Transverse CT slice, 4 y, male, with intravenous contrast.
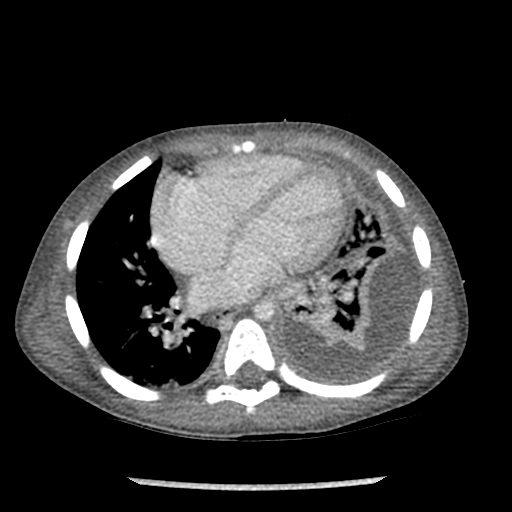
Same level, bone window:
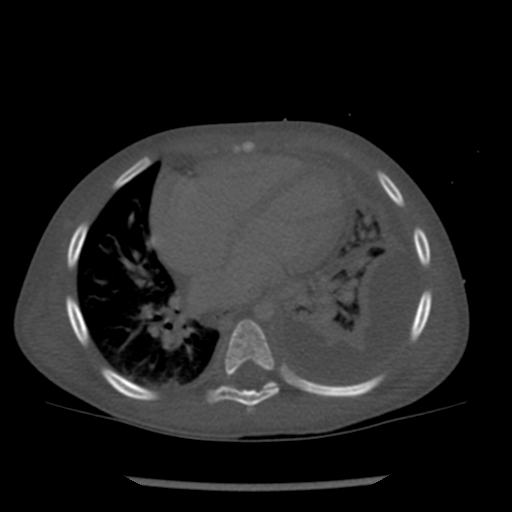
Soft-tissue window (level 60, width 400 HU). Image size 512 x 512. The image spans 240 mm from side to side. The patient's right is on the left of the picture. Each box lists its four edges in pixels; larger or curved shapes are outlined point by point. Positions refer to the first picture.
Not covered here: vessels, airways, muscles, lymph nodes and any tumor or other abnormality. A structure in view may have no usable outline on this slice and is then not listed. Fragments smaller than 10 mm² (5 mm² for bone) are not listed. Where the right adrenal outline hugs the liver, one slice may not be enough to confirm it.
Structures:
- Right lung: outline (154, 163) (159, 164) (159, 169) (147, 211) (145, 248) (155, 253) (174, 288) (165, 303) (155, 306) (149, 302) (139, 306) (134, 318) (138, 323) (134, 328) (125, 328) (129, 334) (120, 348) (143, 330) (169, 353) (183, 346) (191, 359) (192, 346) (188, 339) (198, 331) (198, 326) (215, 330) (218, 337) (207, 364) (188, 381) (179, 375) (179, 368) (174, 369) (171, 375) (162, 373) (154, 378) (133, 369) (115, 367) (92, 338) (78, 299) (78, 261) (90, 227) (108, 201) with a hole (135, 249) (140, 258) (147, 261) (144, 266) (154, 282) (148, 288) (138, 287) (119, 259) (124, 256) (133, 261) (131, 253)
- Heart: outline (254, 153) (300, 157) (330, 169) (337, 176) (345, 198) (344, 220) (337, 245) (322, 264) (263, 295) (241, 304) (199, 311) (188, 300) (154, 245) (151, 205) (155, 188) (162, 177) (178, 168)
- Esophagus: left=201, top=306, right=241, bottom=324
- Spinal canal: left=236, top=362, right=261, bottom=386
- Bones: outline (67, 296) (70, 296) (76, 302) (87, 329) (88, 342) (85, 346) (78, 340) (69, 322) (65, 303); outline (83, 222) (87, 222) (87, 230) (76, 262) (74, 266) (70, 269) (67, 265) (67, 248) (72, 234) (76, 228); outline (104, 367) (112, 370) (143, 388) (155, 392) (158, 396) (157, 398) (152, 400) (138, 400) (129, 398) (120, 393) (102, 375) (101, 369); outline (145, 156) (148, 157) (150, 160) (150, 163) (146, 167) (120, 186) (116, 188) (112, 186) (121, 174); outline (269, 381) (273, 381) (277, 384) (279, 388) (278, 392) (254, 405) (253, 409) (249, 412) (247, 410) (246, 405) (233, 400) (224, 399) (213, 403) (207, 401) (206, 397) (208, 391) (214, 390) (222, 385) (233, 386) (238, 390) (254, 389) (256, 391) (259, 391); left=224, top=319, right=274, bottom=376; left=234, top=141, right=254, bottom=151; outline (283, 364) (285, 364) (291, 371) (301, 378) (311, 382) (326, 385) (351, 385) (364, 382) (381, 374) (383, 374) (384, 376) (376, 386) (359, 396) (324, 397) (314, 393) (310, 393) (288, 383) (283, 378) (280, 372) (280, 367); outline (378, 170) (388, 176) (400, 191) (404, 201) (404, 205) (402, 207) (397, 205) (381, 186) (376, 175) (376, 172); outline (425, 290) (431, 291) (432, 300) (430, 312) (422, 332) (414, 342) (411, 342) (411, 324) (419, 299); left=412, top=227, right=430, bottom=267
- Skin surface: outline (264, 121) (315, 122) (356, 134) (391, 158) (425, 196) (450, 242) (467, 303) (467, 338) (451, 371) (415, 401) (352, 425) (320, 433) (264, 435) (235, 440) (181, 437) (125, 423) (76, 397) (44, 375) (18, 342) (15, 313) (38, 244) (72, 190) (106, 160) (155, 134) (198, 125)